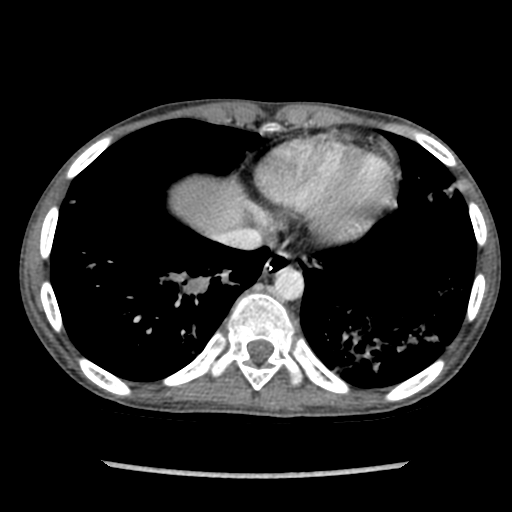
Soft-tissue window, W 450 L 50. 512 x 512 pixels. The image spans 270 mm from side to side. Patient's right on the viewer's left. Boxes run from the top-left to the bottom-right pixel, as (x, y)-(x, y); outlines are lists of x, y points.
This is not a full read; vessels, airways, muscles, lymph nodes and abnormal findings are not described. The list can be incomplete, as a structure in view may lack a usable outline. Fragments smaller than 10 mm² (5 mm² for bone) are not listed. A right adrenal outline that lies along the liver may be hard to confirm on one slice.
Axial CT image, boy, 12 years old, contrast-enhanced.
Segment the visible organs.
- Spinal canal: (248, 340)-(272, 360)
- Right lung: outline (182, 118) (236, 128) (259, 137) (228, 171) (216, 173) (193, 169) (172, 179) (163, 189) (161, 209) (175, 223) (212, 242) (246, 252) (265, 247) (269, 255) (257, 278) (234, 299) (202, 349) (189, 350) (193, 357) (188, 363) (164, 377) (136, 381) (101, 367) (70, 338) (50, 276) (52, 245) (60, 207) (72, 181) (84, 169) (129, 134) (159, 122) with a hole (90, 261) (98, 264) (93, 270) (85, 268) with a hole (223, 267) (229, 268) (232, 271) (230, 278) (241, 284) (223, 286) (218, 277) (213, 278) (208, 290) (199, 296) (200, 302) (196, 306) (192, 298) (184, 296) (180, 306) (175, 308) (177, 285) (165, 282) (161, 286) (157, 282) (157, 277) (167, 271) (184, 269) (194, 276) (212, 275) with a hole (136, 313) (140, 313) (142, 319) (138, 324) (132, 324) (131, 318) with a hole (192, 323) (198, 327) (198, 340) (188, 337) (181, 344) (179, 331)
- Left lung: outline (385, 133) (418, 144) (447, 169) (452, 180) (441, 191) (447, 200) (458, 192) (465, 202) (475, 239) (475, 265) (463, 319) (455, 336) (447, 344) (442, 344) (443, 350) (428, 365) (401, 381) (380, 387) (360, 387) (347, 381) (342, 372) (367, 361) (377, 374) (382, 363) (376, 352) (380, 353) (383, 346) (392, 345) (378, 335) (370, 334) (372, 317) (367, 314) (366, 327) (349, 325) (337, 339) (337, 348) (349, 354) (351, 360) (330, 368) (312, 348) (300, 322) (306, 286) (303, 267) (322, 270) (324, 266) (316, 254) (356, 244) (380, 221) (399, 209) (398, 196) (404, 180) (402, 161) with a hole (423, 322) (426, 323) (425, 333) (433, 331) (442, 342) (432, 344) (422, 340) (398, 354) (395, 346) (413, 332) (413, 327); (358, 338)-(369, 350)
- Heart: outline (330, 129) (370, 133) (391, 146) (399, 167) (394, 200) (367, 232) (349, 243) (323, 250) (282, 247) (267, 238) (250, 218) (238, 187) (240, 170) (250, 154) (269, 142) (292, 134)
- Esophagus: (265, 251)-(288, 276)
- Liver: outline (194, 175) (233, 180) (247, 222) (219, 233) (204, 234) (176, 216) (168, 205) (169, 190) (175, 183)
- Bones: (40, 207)-(57, 257); outline (44, 283) (48, 283) (51, 287) (57, 303) (61, 319) (61, 324) (58, 330) (56, 330) (50, 323) (41, 301) (40, 293); outline (104, 138) (109, 139) (109, 142) (105, 148) (79, 172) (69, 177) (67, 174) (72, 164) (88, 148); outline (84, 359) (116, 377) (127, 387) (129, 392) (126, 394) (117, 394) (93, 382) (83, 372) (81, 368) (80, 361); outline (252, 294) (269, 296) (285, 310) (293, 330) (287, 353) (299, 370) (299, 380) (294, 383) (294, 376) (282, 364) (257, 390) (234, 359) (217, 375) (212, 372) (212, 363) (204, 373) (189, 381) (177, 385) (166, 384) (165, 380) (192, 362) (217, 333) (225, 341) (213, 361) (217, 362) (228, 352) (232, 315) (240, 301) with a hole (259, 338) (273, 344) (274, 350) (268, 359) (275, 365) (272, 368) (256, 369) (242, 363) (249, 358) (246, 344); outline (300, 339) (303, 340) (313, 355) (330, 372) (345, 384) (347, 387) (347, 390) (345, 392) (338, 393) (330, 391) (311, 380) (306, 373) (305, 369) (294, 355) (296, 344); outline (438, 361) (443, 363) (442, 368) (440, 372) (428, 384) (411, 395) (401, 399) (391, 400) (387, 398) (389, 393) (397, 386); outline (417, 133) (424, 134) (438, 142) (449, 152) (455, 163) (453, 165) (448, 165) (440, 160) (416, 139) (415, 134); (468, 275)-(484, 319); (470, 203)-(486, 244)
- Skin surface: outline (207, 99) (325, 102) (381, 112) (428, 131) (460, 161) (481, 192) (493, 219) (499, 244) (500, 278) (495, 305) (479, 340) (462, 366) (443, 386) (406, 407) (370, 415) (278, 418) (163, 413) (135, 409) (104, 399) (79, 384) (55, 361) (28, 319) (19, 284) (22, 241) (37, 202) (66, 162) (103, 132) (154, 108)